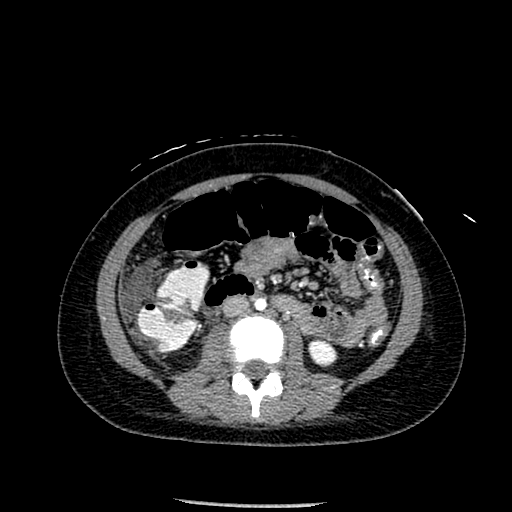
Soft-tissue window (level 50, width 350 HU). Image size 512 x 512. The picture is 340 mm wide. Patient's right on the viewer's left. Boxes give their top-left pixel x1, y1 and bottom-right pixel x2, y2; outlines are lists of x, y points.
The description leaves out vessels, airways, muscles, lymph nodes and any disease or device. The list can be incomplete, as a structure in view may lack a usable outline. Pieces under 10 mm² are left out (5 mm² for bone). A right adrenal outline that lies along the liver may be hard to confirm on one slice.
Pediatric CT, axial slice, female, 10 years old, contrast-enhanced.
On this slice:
| Structure | Location |
|---|---|
| Large intestine | outline [191, 259, 203, 262, 209, 269, 209, 279, 201, 292, 195, 316, 197, 326, 181, 348, 163, 353, 158, 351, 155, 342, 139, 329, 138, 314, 164, 276]; outline [258, 178, 278, 178, 310, 188, 339, 198, 363, 212, 375, 225, 376, 235, 384, 244, 381, 258, 373, 262, 382, 277, 382, 291, 372, 294, 363, 287, 356, 242, 319, 226, 291, 237, 262, 236, 243, 245, 224, 243, 191, 253, 169, 252, 162, 247, 160, 234, 171, 209, 211, 190]; outline [384, 323, 391, 324, 389, 332, 378, 346, 373, 349, 370, 348, 365, 340, 365, 335, 367, 331, 372, 326, 378, 326] |
| Duodenum | outline [233, 272, 241, 272, 248, 276, 253, 281, 255, 287, 264, 295, 262, 297, 251, 297, 239, 294, 231, 295, 223, 302, 216, 314, 209, 315, 205, 313, 202, 308, 202, 299, 207, 287, 216, 279] |
| Small intestine | outline [313, 228, 323, 229, 355, 244, 355, 271, 360, 285, 370, 295, 381, 296, 385, 301, 387, 320, 368, 326, 360, 342, 352, 347, 305, 335, 290, 313, 271, 303, 275, 294, 285, 292, 306, 303, 329, 300, 354, 313, 360, 302, 355, 297, 338, 294, 336, 278, 322, 263, 292, 260, 256, 279, 244, 271, 233, 269, 241, 250, 252, 242, 261, 238, 290, 240] |
| Left kidney | outline [314, 340, 323, 340, 334, 349, 336, 357, 332, 363, 324, 366, 316, 363, 311, 358, 308, 346, 309, 343] |
| Skeleton | outline [247, 316, 260, 316, 264, 319, 273, 321, 279, 327, 282, 333, 283, 343, 277, 361, 268, 363, 260, 358, 251, 358, 243, 362, 237, 360, 237, 347, 230, 340, 231, 331, 237, 322]; outline [237, 373, 243, 374, 247, 378, 254, 390, 257, 390, 260, 387, 269, 374, 276, 373, 280, 377, 282, 386, 281, 392, 274, 396, 265, 395, 261, 399, 259, 403, 259, 414, 257, 417, 251, 414, 252, 406, 249, 398, 245, 394, 239, 394, 232, 387, 233, 376] |
| Outer skin contour | outline [250, 140, 308, 144, 367, 168, 413, 206, 439, 245, 461, 296, 465, 315, 465, 348, 451, 391, 434, 412, 416, 425, 388, 437, 336, 445, 262, 447, 197, 443, 148, 437, 119, 429, 93, 412, 70, 386, 58, 353, 58, 308, 68, 271, 94, 225, 119, 196, 161, 165, 207, 146] |